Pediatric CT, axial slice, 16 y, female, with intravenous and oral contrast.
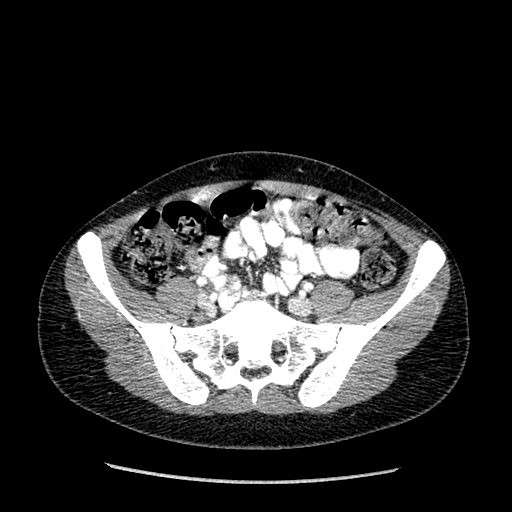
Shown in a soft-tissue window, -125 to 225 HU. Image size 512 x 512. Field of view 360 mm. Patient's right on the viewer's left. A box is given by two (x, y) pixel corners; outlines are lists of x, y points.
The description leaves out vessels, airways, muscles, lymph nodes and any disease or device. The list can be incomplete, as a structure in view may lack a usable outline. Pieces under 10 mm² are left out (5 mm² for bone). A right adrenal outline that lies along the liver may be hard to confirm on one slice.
Structures:
- Small intestine: outline (238, 186) (257, 186) (273, 198) (289, 198) (291, 221) (302, 238) (319, 245) (358, 251) (355, 274) (349, 279) (308, 274) (289, 295) (252, 296) (228, 311) (221, 311) (218, 292) (201, 271) (213, 253) (205, 232) (205, 209) (216, 195)
- Large intestine: outline (181, 198) (194, 200) (203, 210) (203, 237) (210, 248) (208, 257) (198, 268) (182, 263) (170, 279) (159, 285) (152, 287) (135, 283) (119, 262) (120, 246) (126, 233) (149, 208); outline (302, 198) (323, 198) (343, 204) (376, 224) (384, 234) (386, 247) (396, 263) (393, 279) (379, 289) (366, 290) (360, 284) (362, 251) (359, 248) (307, 239) (292, 219) (292, 205)
- Bones: outline (88, 232) (99, 239) (109, 282) (132, 316) (140, 321) (171, 322) (185, 328) (209, 324) (244, 300) (264, 300) (279, 312) (309, 324) (365, 325) (397, 301) (424, 243) (429, 240) (436, 243) (445, 260) (429, 283) (364, 345) (338, 390) (325, 403) (308, 407) (299, 398) (303, 383) (329, 354) (314, 347) (311, 364) (291, 383) (270, 382) (263, 386) (256, 394) (254, 404) (251, 400) (253, 394) (246, 386) (219, 387) (206, 373) (194, 367) (195, 352) (179, 352) (181, 360) (208, 389) (205, 401) (193, 405) (169, 390) (140, 333) (92, 281) (78, 250) (79, 239) with a hole (275, 339) (288, 352) (280, 366) (270, 357) (271, 343) with a hole (232, 341) (237, 344) (239, 355) (234, 364) (221, 356) (223, 346) with a hole (265, 364) (271, 372) (264, 378) (248, 381) (240, 375) (244, 366)
- Skin surface: outline (248, 150) (306, 156) (346, 170) (403, 205) (430, 226) (447, 245) (465, 289) (469, 347) (459, 379) (433, 408) (395, 427) (338, 443) (303, 449) (227, 450) (173, 443) (125, 429) (80, 408) (54, 385) (40, 356) (38, 300) (48, 268) (66, 241) (105, 208) (153, 178) (200, 158)